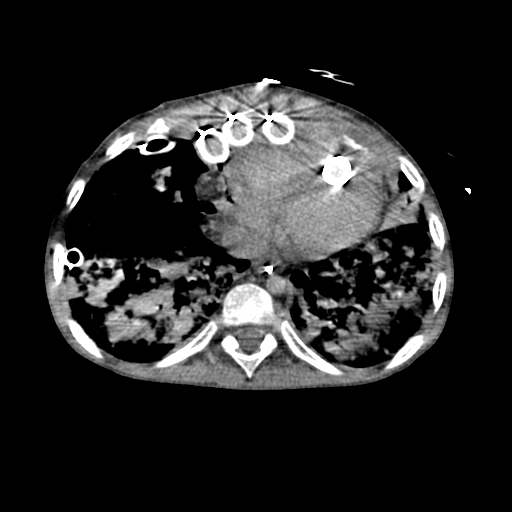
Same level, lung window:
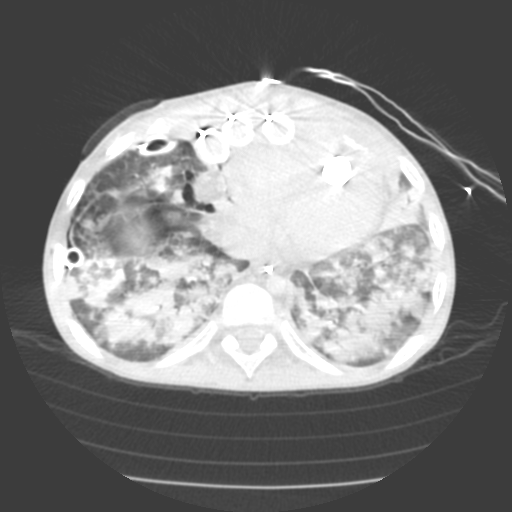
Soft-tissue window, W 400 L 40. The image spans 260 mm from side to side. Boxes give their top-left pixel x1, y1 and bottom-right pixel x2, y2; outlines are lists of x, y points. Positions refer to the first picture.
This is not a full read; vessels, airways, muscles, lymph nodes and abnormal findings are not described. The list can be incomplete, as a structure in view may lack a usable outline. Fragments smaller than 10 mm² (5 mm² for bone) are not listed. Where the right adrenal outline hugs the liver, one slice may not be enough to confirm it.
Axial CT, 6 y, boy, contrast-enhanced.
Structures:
- Right lung: outline [178, 140, 191, 143, 205, 168, 195, 179, 193, 188, 196, 196, 212, 204, 214, 210, 203, 215, 200, 229, 227, 254, 245, 260, 247, 266, 243, 270, 239, 271, 230, 263, 212, 267, 209, 256, 190, 255, 180, 248, 174, 251, 173, 257, 167, 258, 157, 249, 142, 247, 131, 250, 113, 242, 104, 251, 87, 257, 79, 248, 67, 246, 65, 236, 70, 214, 95, 172, 128, 150, 136, 150, 143, 156, 164, 154, 172, 150] with a hole [167, 165, 172, 168, 172, 174, 167, 179, 167, 188, 159, 192, 153, 187, 150, 176, 157, 168]; outline [77, 298, 82, 299, 93, 308, 104, 309, 100, 327, 103, 335, 112, 346, 119, 343, 136, 344, 143, 340, 149, 344, 154, 342, 168, 345, 170, 347, 169, 349, 159, 358, 151, 361, 128, 361, 115, 356, 102, 348, 87, 333, 73, 315, 70, 302]; x1=175 y1=294 x2=185 y2=305; x1=176 y1=278 x2=195 y2=292
- Heart: outline [266, 109, 289, 110, 343, 126, 361, 135, 378, 151, 383, 176, 381, 211, 373, 229, 360, 241, 308, 261, 287, 261, 273, 251, 242, 259, 222, 245, 219, 236, 221, 213, 227, 204, 235, 200, 223, 172, 228, 160, 219, 163, 203, 160, 195, 149, 196, 139, 205, 128, 228, 116]
- Spinal canal: x1=235 y1=325 x2=263 y2=348
- Esophagus: x1=253 y1=253 x2=283 y2=277
- Left lung: outline [420, 206, 428, 223, 432, 260, 431, 306, 421, 328, 379, 366, 355, 368, 328, 361, 308, 344, 292, 321, 289, 307, 294, 289, 286, 274, 287, 269, 302, 262, 325, 258, 377, 230, 409, 222]; x1=398 y1=175 x2=410 y2=189
- Skeleton: x1=53 y1=244 x2=65 y2=285; x1=68 y1=180 x2=83 y2=209; outline [68, 320, 75, 322, 82, 329, 97, 348, 101, 356, 100, 357, 89, 352, 77, 341, 70, 329]; x1=107 y1=133 x2=133 y2=157; x1=148 y1=118 x2=168 y2=133; outline [211, 322, 215, 324, 216, 328, 207, 343, 201, 349, 173, 364, 163, 367, 158, 366, 159, 362, 192, 341]; outline [268, 334, 270, 334, 275, 340, 275, 351, 272, 350, 268, 353, 257, 364, 250, 376, 248, 375, 246, 370, 225, 349, 222, 349, 220, 346, 220, 344, 227, 336, 231, 336, 237, 342, 238, 347, 241, 349, 242, 352, 245, 355, 250, 356, 256, 352]; x1=224 y1=284 x2=276 y2=325; outline [284, 321, 287, 322, 297, 337, 307, 348, 340, 372, 337, 374, 333, 374, 323, 371, 297, 355, 289, 346, 282, 333, 281, 325]; outline [420, 335, 422, 336, 423, 342, 415, 352, 406, 360, 389, 368, 387, 366, 396, 354, 412, 338]; x1=400 y1=157 x2=423 y2=191; x1=429 y1=214 x2=444 y2=248; x1=433 y1=273 x2=446 y2=309
- Outer skin contour: outline [261, 80, 273, 80, 319, 94, 365, 114, 389, 132, 418, 165, 441, 209, 453, 259, 451, 301, 438, 337, 413, 362, 388, 376, 355, 385, 302, 389, 224, 389, 162, 383, 118, 373, 84, 357, 65, 339, 54, 319, 44, 276, 50, 232, 74, 177, 101, 142, 136, 114, 173, 99]